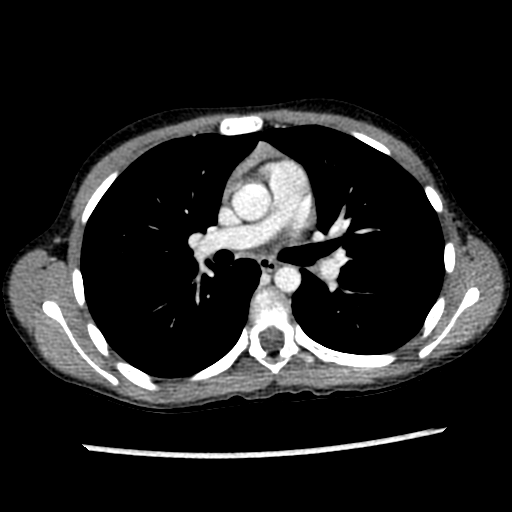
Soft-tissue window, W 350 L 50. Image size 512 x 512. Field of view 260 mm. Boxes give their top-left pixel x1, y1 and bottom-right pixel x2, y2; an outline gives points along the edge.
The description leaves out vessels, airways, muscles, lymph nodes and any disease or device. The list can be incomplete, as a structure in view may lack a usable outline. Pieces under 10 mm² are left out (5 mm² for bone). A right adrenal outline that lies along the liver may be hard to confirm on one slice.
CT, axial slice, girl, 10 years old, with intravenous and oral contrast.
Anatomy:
Spinal canal at outline [270, 327, 278, 328, 284, 333, 283, 344, 279, 348, 274, 350, 266, 349, 260, 341, 261, 333, 265, 329]. Right lung at outline [267, 130, 274, 131, 274, 142, 259, 139, 227, 176, 215, 222, 187, 237, 187, 246, 197, 264, 197, 271, 190, 282, 195, 286, 193, 300, 196, 306, 200, 305, 202, 277, 212, 278, 215, 275, 208, 263, 215, 262, 217, 252, 227, 250, 234, 260, 253, 260, 259, 267, 259, 278, 249, 298, 247, 316, 237, 340, 217, 360, 187, 375, 162, 377, 143, 371, 107, 341, 88, 306, 81, 261, 88, 220, 118, 177, 156, 146, 201, 134, 241, 136]. The left lung is at outline [297, 126, 329, 128, 386, 155, 418, 183, 435, 212, 443, 239, 441, 286, 419, 329, 390, 351, 351, 353, 327, 347, 308, 335, 294, 315, 292, 297, 302, 283, 303, 268, 324, 284, 330, 293, 337, 290, 344, 294, 356, 293, 342, 286, 338, 280, 342, 267, 352, 259, 343, 245, 309, 265, 298, 265, 280, 258, 280, 253, 286, 248, 343, 238, 352, 222, 346, 213, 348, 204, 345, 202, 327, 230, 320, 230, 316, 197, 305, 167, 262, 138, 262, 133, 267, 130] with a hole [369, 226, 380, 230, 361, 235, 353, 233, 360, 227]. Thymus: outline [260, 141, 282, 152, 283, 155, 267, 157, 248, 168, 235, 180, 232, 180, 231, 175, 235, 168, 254, 150]. Esophagus at x1=258 y1=256 x2=276 y2=272. Bones: outline [47, 301, 54, 302, 58, 306, 67, 328, 80, 349, 101, 370, 113, 376, 117, 381, 116, 383, 112, 383, 97, 371, 74, 346, 63, 326, 58, 321, 50, 317, 43, 310, 42, 306]; x1=72 y1=271 x2=83 y2=303; outline [112, 174, 114, 174, 115, 177, 100, 197, 87, 218, 84, 220, 82, 218, 82, 215, 88, 201, 101, 184]; x1=88 y1=325 x2=107 y2=354; outline [119, 364, 127, 364, 139, 370, 146, 375, 149, 382, 154, 387, 152, 389, 148, 389, 137, 385, 129, 380, 119, 370]; outline [274, 310, 285, 313, 288, 324, 294, 329, 298, 326, 306, 336, 325, 348, 360, 356, 389, 356, 391, 360, 378, 367, 343, 365, 334, 361, 325, 361, 294, 339, 297, 350, 286, 359, 275, 373, 250, 353, 251, 343, 248, 338, 245, 347, 226, 369, 209, 377, 199, 378, 196, 376, 225, 356, 238, 342, 244, 330, 249, 334, 266, 311] with a hole [271, 324, 281, 329, 285, 338, 280, 354, 286, 359, 276, 364, 267, 364, 262, 359, 265, 352, 257, 337, 260, 330]; outline [251, 116, 255, 116, 259, 118, 261, 121, 261, 124, 257, 129, 232, 134, 224, 133, 221, 129, 222, 122, 228, 118, 243, 118]; outline [356, 134, 363, 134, 379, 142, 387, 148, 388, 152, 385, 153, 373, 147, 359, 139, 355, 135]; outline [470, 288, 476, 288, 479, 293, 476, 301, 466, 307, 455, 318, 452, 326, 439, 342, 426, 355, 421, 356, 420, 352, 426, 346, 434, 342, 450, 323, 458, 310, 464, 296]; x1=425 y1=299 x2=443 y2=334; x1=426 y1=188 x2=441 y2=210; x1=444 y1=244 x2=454 y2=271. Skin surface at outline [304, 98, 337, 99, 371, 110, 404, 128, 426, 149, 462, 209, 510, 265, 510, 298, 488, 333, 457, 359, 385, 391, 328, 396, 287, 394, 261, 401, 231, 399, 159, 412, 137, 409, 108, 399, 63, 381, 46, 370, 10, 322, 1, 299, 1, 276, 15, 255, 56, 216, 74, 177, 92, 151, 124, 126, 161, 111, 183, 107, 260, 105].